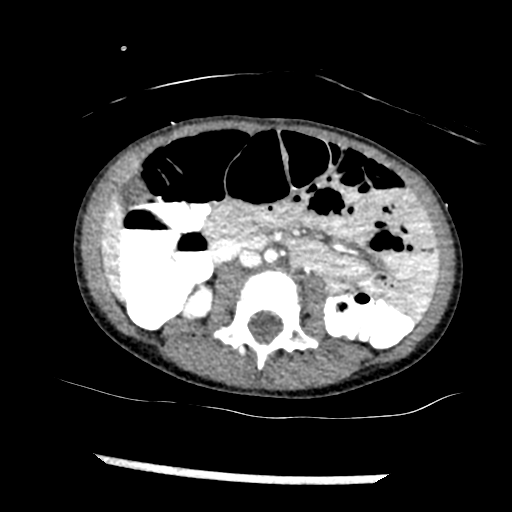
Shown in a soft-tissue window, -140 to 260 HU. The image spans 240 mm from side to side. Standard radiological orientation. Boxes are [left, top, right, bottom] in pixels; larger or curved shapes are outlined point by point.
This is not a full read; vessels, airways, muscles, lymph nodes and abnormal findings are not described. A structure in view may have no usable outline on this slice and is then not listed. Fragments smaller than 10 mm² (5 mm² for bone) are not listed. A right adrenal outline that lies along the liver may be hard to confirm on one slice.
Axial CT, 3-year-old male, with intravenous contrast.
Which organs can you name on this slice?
Liver, gallbladder, duodenum, small intestine, large intestine and right kidney.
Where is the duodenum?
Outline 259,233 268,233 272,235 271,243 264,249 253,250 246,246 234,258 228,261 217,262 214,260 211,253 211,242 213,240 229,239 237,242 244,241 252,238.
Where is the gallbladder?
Outline 131,176 137,176 140,179 146,197 143,201 139,203 123,204 120,199 120,188 122,183.
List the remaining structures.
- Liver: outline 114,189 117,191 118,200 123,208 119,223 119,271 122,295 121,300 113,294 106,280 99,245 102,225
- Small intestine: outline 329,139 355,146 398,172 412,184 427,210 439,251 439,273 429,307 418,323 411,314 365,286 329,294 322,280 309,268 292,267 288,250 281,242 281,229 259,231 243,240 228,237 210,239 202,230 207,218 227,198 242,204 267,206 289,198 320,179 332,164
- Large intestine: outline 224,126 242,128 252,137 257,130 266,128 292,129 317,136 326,142 329,149 329,166 310,184 272,203 254,205 227,195 200,228 209,240 214,264 210,279 193,288 177,315 156,330 146,329 135,324 128,315 121,277 120,234 124,206 138,205 148,198 138,168 145,154 158,144; outline 358,288 373,292 391,306 411,316 415,326 397,344 385,350 377,350 361,343 330,336 323,322 326,300 330,296 344,295
- Right kidney: outline 201,284 208,284 212,287 213,296 211,308 204,317 194,320 186,319 182,315 184,305 191,293 196,287
- Bones: outline 266,271 280,271 291,279 299,307 299,326 307,336 317,342 317,346 296,348 290,352 282,347 277,348 266,356 260,369 257,364 257,353 251,346 243,343 244,351 241,353 237,348 215,337 214,333 232,323 241,291 250,277 with a hole 262,309 276,313 283,322 282,331 268,345 257,343 247,326 250,316
- Skin surface: outline 218,117 303,122 336,128 385,149 414,167 431,183 443,200 457,233 462,277 453,315 438,341 424,356 393,375 335,395 310,399 259,397 216,391 174,377 124,349 99,326 80,292 73,255 76,219 88,187 103,166 132,142 173,124